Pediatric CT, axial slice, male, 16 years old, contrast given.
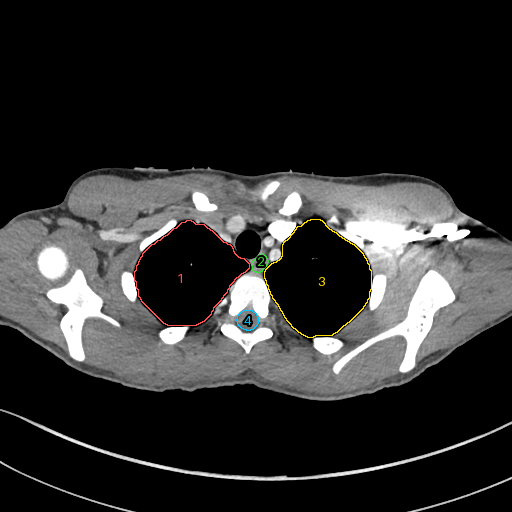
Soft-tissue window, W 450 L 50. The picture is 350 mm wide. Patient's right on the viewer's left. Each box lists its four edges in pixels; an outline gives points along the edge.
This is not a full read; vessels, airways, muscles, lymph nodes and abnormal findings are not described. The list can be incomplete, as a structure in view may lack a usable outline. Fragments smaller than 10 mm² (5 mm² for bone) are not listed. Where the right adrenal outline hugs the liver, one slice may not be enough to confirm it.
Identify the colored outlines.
1: right lung
2: esophagus
3: left lung
4: spinal canal
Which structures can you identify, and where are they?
| Organ or tissue | Where |
|---|---|
| Spinal canal | left=236, top=310, right=258, bottom=330 |
| Right lung | outline (186, 220) (204, 224) (212, 230) (249, 263) (249, 268) (234, 280) (204, 321) (196, 325) (167, 325) (141, 301) (134, 271) (142, 253) (151, 244) |
| Left lung | outline (310, 219) (322, 220) (354, 244) (363, 253) (371, 270) (367, 302) (332, 335) (307, 337) (293, 328) (272, 298) (264, 278) (265, 269) (281, 257) (283, 242) (297, 226) |
| Esophagus | left=251, top=253, right=268, bottom=272 |
| Skeleton | left=38, top=247, right=67, bottom=279; outline (76, 270) (81, 270) (87, 285) (101, 299) (100, 312) (118, 324) (115, 325) (98, 316) (86, 317) (81, 329) (81, 343) (84, 353) (82, 360) (75, 359) (70, 355) (66, 339) (60, 327) (60, 322) (69, 311) (69, 308) (63, 303) (52, 301) (47, 296) (47, 293) (51, 289) (60, 288) (67, 284); left=121, top=272, right=136, bottom=301; outline (171, 220) (174, 220) (175, 224) (170, 229) (153, 240) (143, 249) (140, 249) (140, 244) (146, 238) (157, 232); left=160, top=327, right=186, bottom=344; left=192, top=192, right=217, bottom=211; outline (223, 324) (232, 324) (242, 333) (249, 334) (253, 333) (258, 328) (261, 327) (268, 328) (272, 332) (272, 334) (270, 337) (256, 342) (247, 353) (239, 343) (222, 332) (221, 327); left=229, top=275, right=269, bottom=318; left=262, top=181, right=279, bottom=199; left=279, top=192, right=301, bottom=215; left=314, top=338, right=342, bottom=354; outline (430, 270) (436, 271) (447, 282) (454, 298) (450, 303) (435, 311) (431, 327) (417, 349) (414, 365) (407, 371) (400, 371) (399, 367) (405, 355) (407, 341) (403, 335) (396, 334) (380, 339) (364, 348) (348, 360) (336, 373) (333, 367) (341, 358) (406, 318) (409, 303) (421, 279); left=340, top=231, right=363, bottom=244; left=370, top=274, right=386, bottom=309 |
| Outer skin contour | outline (135, 167) (168, 170) (211, 168) (249, 176) (303, 172) (324, 176) (389, 173) (426, 178) (442, 187) (460, 210) (510, 239) (511, 316) (479, 333) (405, 383) (344, 399) (305, 399) (247, 384) (194, 390) (149, 390) (84, 373) (17, 330) (0, 324) (0, 229) (20, 214) (56, 204) (71, 185) (88, 172) |